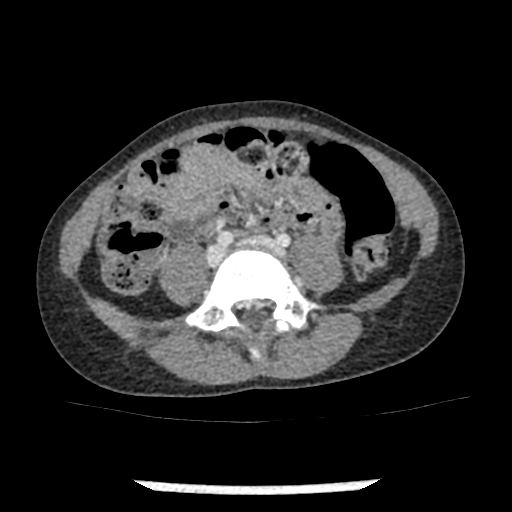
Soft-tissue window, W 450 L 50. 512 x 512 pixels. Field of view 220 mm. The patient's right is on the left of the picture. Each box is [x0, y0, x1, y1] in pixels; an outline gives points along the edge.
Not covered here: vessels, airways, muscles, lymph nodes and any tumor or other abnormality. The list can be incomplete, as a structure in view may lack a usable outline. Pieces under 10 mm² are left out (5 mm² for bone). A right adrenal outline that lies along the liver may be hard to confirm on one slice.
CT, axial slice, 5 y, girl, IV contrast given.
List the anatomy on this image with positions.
- Large intestine: outline 147,158 156,161 159,173 167,179 164,211 168,251 164,261 151,275 150,287 138,295 125,296 109,289 102,279 95,235 102,210 116,181; [161, 146, 180, 160]; outline 236,126 259,130 275,148 292,141 341,141 360,150 372,162 392,193 396,216 389,262 374,280 362,283 348,270 339,242 343,231 343,209 339,199 312,177 286,179 268,165 241,165 224,142 226,132
- Small intestine: outline 216,131 222,133 224,146 242,168 269,167 280,180 285,181 309,179 334,196 341,208 339,231 330,234 279,225 268,231 241,235 227,228 224,216 217,216 210,240 173,243 166,213 169,179 161,172 159,161 178,160 181,144 with a hole 240,188 246,190 251,201 258,200 264,207 269,207 283,195 292,194 301,210 296,211 289,202 285,202 281,210 264,214 256,227 243,229 230,209 228,195; [267, 128, 285, 145]
- Skeleton: outline 240,250 267,253 282,265 299,293 312,305 302,325 280,330 274,317 275,303 269,298 234,303 231,311 237,323 217,331 203,329 187,321 203,303 222,262
- Outer skin contour: outline 260,100 292,102 327,113 401,152 437,182 453,208 463,243 463,282 450,319 432,342 408,359 365,375 322,385 256,389 207,397 148,397 119,393 91,382 60,355 40,314 37,261 50,219 79,184 159,122 201,106